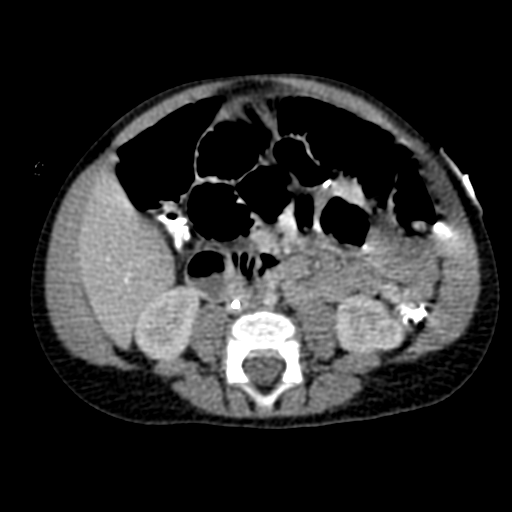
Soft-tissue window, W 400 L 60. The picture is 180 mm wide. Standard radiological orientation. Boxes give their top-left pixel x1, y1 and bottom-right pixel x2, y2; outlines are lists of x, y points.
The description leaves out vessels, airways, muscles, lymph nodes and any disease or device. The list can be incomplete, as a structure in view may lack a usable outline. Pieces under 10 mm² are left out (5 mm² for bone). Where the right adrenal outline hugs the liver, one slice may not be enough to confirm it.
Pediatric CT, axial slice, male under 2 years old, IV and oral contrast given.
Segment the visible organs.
The liver is at outline [106, 161, 110, 163, 127, 203, 166, 241, 174, 265, 172, 281, 137, 310, 129, 343, 123, 349, 110, 339, 94, 316, 84, 293, 79, 267, 80, 234, 86, 202]. The large intestine is at outline [205, 96, 220, 96, 223, 102, 196, 147, 196, 178, 185, 201, 191, 235, 187, 246, 177, 253, 169, 237, 131, 204, 118, 181, 113, 160, 119, 145, 146, 125, 185, 102]; outline [288, 134, 295, 134, 298, 136, 305, 143, 312, 155, 325, 168, 327, 178, 321, 185, 312, 188, 300, 186, 272, 157, 272, 145, 278, 139]; x1=395 y1=301 x2=430 y2=325. Right kidney at outline [179, 286, 193, 289, 198, 297, 198, 307, 189, 339, 183, 350, 174, 357, 165, 359, 150, 357, 139, 348, 136, 342, 134, 330, 137, 318, 152, 299]. The duodenum is at outline [208, 246, 266, 251, 279, 256, 300, 255, 305, 262, 305, 271, 296, 279, 271, 278, 250, 296, 208, 301, 186, 281, 184, 273, 189, 258, 197, 250]. Small intestine at outline [277, 91, 304, 92, 344, 106, 385, 127, 409, 147, 423, 172, 439, 214, 439, 271, 432, 297, 410, 307, 358, 291, 334, 302, 312, 299, 291, 305, 282, 284, 297, 282, 308, 273, 307, 260, 301, 253, 287, 246, 264, 249, 225, 242, 206, 243, 197, 237, 190, 222, 187, 201, 198, 180, 197, 151, 201, 141, 216, 121, 237, 116, 250, 98]. Stomach at x1=222 y1=96 x2=245 y2=116. The left kidney is at outline [355, 295, 374, 298, 384, 304, 389, 314, 404, 331, 404, 335, 397, 345, 370, 352, 350, 351, 340, 346, 336, 331, 336, 311, 344, 299]. Bones: outline [262, 311, 280, 315, 294, 327, 292, 335, 286, 340, 294, 340, 298, 344, 297, 362, 301, 375, 299, 382, 282, 390, 269, 405, 260, 403, 245, 387, 264, 398, 270, 396, 284, 383, 283, 375, 287, 364, 276, 349, 249, 351, 241, 362, 242, 371, 247, 378, 246, 382, 231, 383, 226, 374, 227, 346, 229, 340, 235, 338, 232, 334, 232, 326, 242, 316]. Skin surface at outline [264, 73, 324, 76, 360, 88, 393, 108, 452, 158, 463, 183, 481, 208, 497, 267, 499, 309, 487, 351, 472, 375, 447, 398, 427, 407, 375, 419, 318, 427, 258, 429, 145, 425, 99, 411, 74, 394, 60, 379, 44, 355, 34, 331, 30, 311, 30, 276, 38, 238, 50, 206, 82, 155, 116, 120, 136, 105, 186, 82].